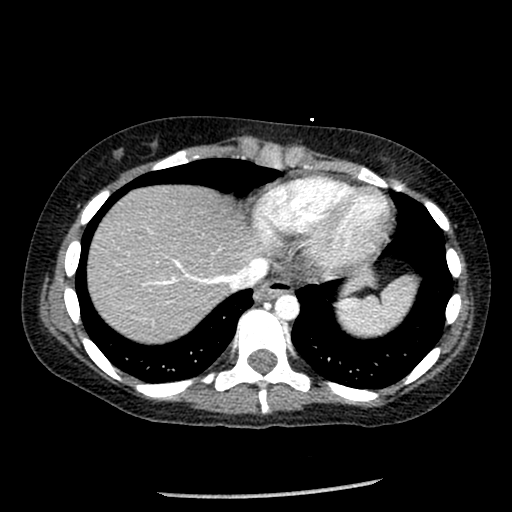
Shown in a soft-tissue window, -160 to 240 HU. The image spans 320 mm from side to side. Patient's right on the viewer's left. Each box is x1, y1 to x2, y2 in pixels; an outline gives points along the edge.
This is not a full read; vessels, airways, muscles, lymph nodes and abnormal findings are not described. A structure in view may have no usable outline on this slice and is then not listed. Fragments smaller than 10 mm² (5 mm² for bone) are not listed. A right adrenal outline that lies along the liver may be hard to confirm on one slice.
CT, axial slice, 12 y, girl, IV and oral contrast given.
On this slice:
Spinal canal: x1=247 y1=348 x2=278 y2=374
Right lung: outline [216, 158, 243, 160, 275, 170, 278, 174, 269, 181, 239, 191, 223, 191, 201, 183, 176, 182, 130, 187, 107, 208, 89, 240, 85, 256, 85, 289, 89, 301, 106, 326, 133, 344, 160, 347, 177, 342, 194, 331, 233, 295, 243, 291, 251, 294, 251, 304, 239, 308, 233, 335, 205, 368, 188, 375, 178, 373, 174, 367, 163, 363, 164, 377, 144, 379, 112, 362, 86, 329, 76, 290, 82, 237, 106, 201, 140, 176]; about 38.1 cm² on this slice
Left lung: outline [399, 194, 419, 203, 443, 237, 451, 291, 443, 310, 441, 332, 432, 347, 409, 371, 386, 385, 371, 386, 357, 375, 352, 379, 330, 378, 316, 370, 292, 340, 294, 323, 302, 308, 297, 292, 306, 286, 328, 287, 331, 296, 324, 299, 330, 306, 331, 318, 337, 330, 349, 340, 371, 342, 395, 332, 412, 312, 425, 277, 409, 259, 389, 250, 400, 218]; about 45.5 cm² on this slice
Heart: outline [308, 174, 329, 176, 351, 186, 374, 186, 384, 194, 389, 205, 389, 228, 380, 250, 368, 264, 335, 278, 326, 278, 314, 263, 301, 255, 274, 256, 262, 251, 250, 221, 256, 200, 271, 187]; about 41.6 cm² on this slice
Esophagus: x1=261 y1=278 x2=293 y2=299; about 2.1 cm² on this slice
Right breast: x1=110 y1=136 x2=163 y2=157; about 3.1 cm² on this slice
Liver: outline [156, 185, 196, 185, 225, 195, 240, 211, 259, 248, 227, 279, 228, 291, 189, 331, 169, 341, 145, 343, 124, 335, 101, 317, 88, 291, 86, 272, 92, 241, 107, 213, 131, 190]; outline [365, 267, 371, 267, 374, 270, 378, 278, 378, 286, 374, 288, 368, 285, 363, 285, 347, 295, 341, 297, 340, 293, 346, 283, 348, 276, 352, 272]; about 80.7 cm² on this slice
Spleen: outline [404, 274, 418, 274, 421, 279, 411, 306, 398, 324, 390, 330, 370, 338, 356, 337, 341, 326, 336, 315, 336, 302, 346, 297, 363, 299, 372, 295, 378, 298, 388, 283]; about 12.6 cm² on this slice
Skeleton: x1=64 y1=241 x2=80 y2=275; x1=64 y1=288 x2=79 y2=322; outline [104, 191, 108, 193, 106, 199, 89, 220, 85, 223, 82, 223, 81, 215, 86, 206, 96, 196]; outline [85, 338, 91, 341, 107, 359, 119, 377, 119, 379, 116, 379, 106, 373, 90, 357, 83, 343, 83, 340]; x1=137 y1=381 x2=191 y2=397; outline [182, 151, 185, 152, 185, 157, 187, 160, 186, 162, 171, 165, 168, 167, 154, 169, 154, 166, 159, 162]; x1=203 y1=374 x2=213 y2=382; outline [252, 310, 264, 310, 277, 316, 286, 339, 285, 355, 288, 365, 292, 371, 308, 378, 309, 388, 306, 391, 296, 389, 285, 382, 273, 383, 265, 379, 240, 382, 221, 391, 216, 389, 215, 382, 218, 375, 231, 370, 238, 360, 239, 348, 236, 336, 239, 322] with a hole [259, 348, 266, 348, 277, 356, 276, 366, 263, 377, 246, 361, 247, 357]; x1=258 y1=390 x2=268 y2=411; outline [329, 383, 334, 383, 358, 390, 365, 390, 376, 394, 376, 396, 373, 399, 366, 401, 349, 400, 335, 393, 330, 387]; outline [362, 168, 377, 176, 386, 185, 383, 187, 360, 179, 358, 175]; outline [435, 348, 439, 349, 439, 354, 436, 360, 421, 375, 414, 380, 406, 383, 406, 380, 415, 367]; outline [427, 202, 433, 204, 444, 215, 448, 222, 448, 228, 446, 230, 442, 228, 434, 219, 426, 206]; x1=446 y1=249 x2=461 y2=276; x1=446 y1=294 x2=460 y2=323
Outer skin contour: outline [172, 116, 227, 116, 368, 132, 419, 154, 459, 189, 483, 232, 489, 256, 491, 291, 479, 347, 466, 374, 447, 397, 418, 417, 376, 427, 199, 427, 160, 423, 130, 415, 60, 378, 44, 365, 31, 348, 24, 331, 21, 295, 28, 249, 49, 196, 68, 169, 103, 139, 130, 126]